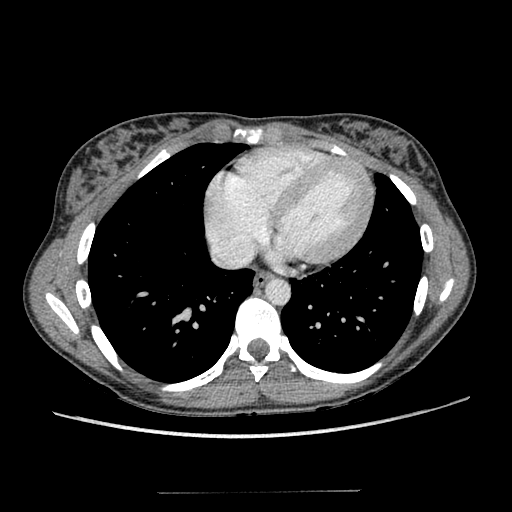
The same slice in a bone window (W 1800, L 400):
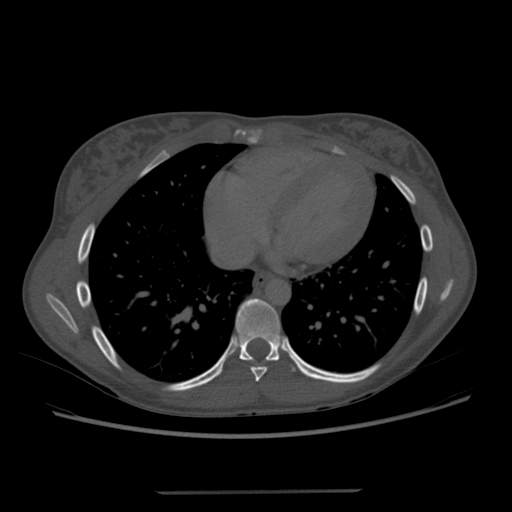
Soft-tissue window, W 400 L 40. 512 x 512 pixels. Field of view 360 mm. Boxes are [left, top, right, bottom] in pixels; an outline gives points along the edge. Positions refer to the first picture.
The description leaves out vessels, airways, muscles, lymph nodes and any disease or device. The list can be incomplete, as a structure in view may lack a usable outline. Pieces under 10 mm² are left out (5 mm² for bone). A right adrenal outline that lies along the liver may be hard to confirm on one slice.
Transverse CT slice, 16 y, female, with intravenous and oral contrast.
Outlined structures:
[{"structure": "right breast", "location": ["outline 194,112 221,114 223,117 163,143 82,210 64,221 52,223 61,174 86,142 134,118"]},
{"structure": "right lung", "location": ["outline 198,144 239,144 242,147 213,174 205,187 201,203 201,240 207,257 217,268 251,272 251,288 235,308 231,332 219,356 194,375 165,380 152,377 131,365 103,329 90,288 90,253 98,227 124,194 159,165 with a hole 141,289 147,290 149,295 134,299 with a hole 200,303 206,306 205,312 197,308 with a hole 186,305 193,308 200,326 197,330 185,326 175,334 169,326 169,319"]},
{"structure": "heart", "location": ["outline 282,142 306,144 326,154 356,160 366,168 373,180 375,195 365,229 345,254 302,277 275,276 251,267 219,267 210,258 204,223 204,197 210,181 239,154 258,146"]},
{"structure": "spinal canal", "location": ["[247, 338, 270, 357]"]},
{"structure": "esophagus", "location": ["[255, 272, 266, 286]"]},
{"structure": "left lung", "location": ["outline 378,175 386,177 405,199 419,232 421,261 409,318 394,343 371,364 354,371 325,369 308,362 294,349 282,325 282,311 292,297 294,283 301,283 331,268 363,237 374,210 with a hole 357,315 363,316 365,322 358,322 355,319 with a hole 316,321 322,324 318,330 310,327"]},
{"structure": "left breast", "location": ["outline 344,113 384,120 411,135 427,152 437,170 444,189 445,209 439,207 417,181 400,169 291,118"]},
{"structure": "bones", "location": ["outline 48,293 57,298 67,308 77,326 77,333 71,330 53,310 46,299 46,294", "[75, 281, 90, 307]", "outline 90,224 93,224 94,226 93,237 91,240 87,256 80,263 77,260 77,249 79,241 84,230", "outline 93,326 98,327 104,334 115,353 116,361 120,368 117,368 113,365 98,347 92,335", "outline 162,150 165,150 169,154 169,156 141,176 139,174 140,172", "outline 255,297 268,303 275,310 279,321 279,335 285,337 294,352 311,366 338,374 360,372 375,365 379,365 378,368 357,382 334,383 314,379 302,373 288,353 280,348 277,360 267,360 265,357 270,350 269,344 258,337 252,339 246,348 252,360 240,359 238,346 225,359 221,372 207,383 183,391 169,390 167,388 170,385 194,378 210,369 218,361 232,337 238,335 236,318 240,306 246,300", "[235, 130, 246, 135]", "[247, 130, 259, 143]", "[250, 365, 267, 381]", "[332, 146, 344, 154]", "outline 391,175 396,176 400,179 413,192 416,200 415,203 411,203 406,198 391,179", "[414, 277, 427, 313]", "[420, 224, 433, 251]", "[440, 279, 453, 301]"]},
{"structure": "skin surface", "location": ["outline 168,112 221,112 249,118 352,113 386,120 408,132 432,158 473,249 475,282 458,320 413,369 388,386 337,407 299,413 229,417 159,413 124,401 79,371 41,338 28,318 23,299 28,267 50,226 58,182 74,153 92,137 120,122"]}]